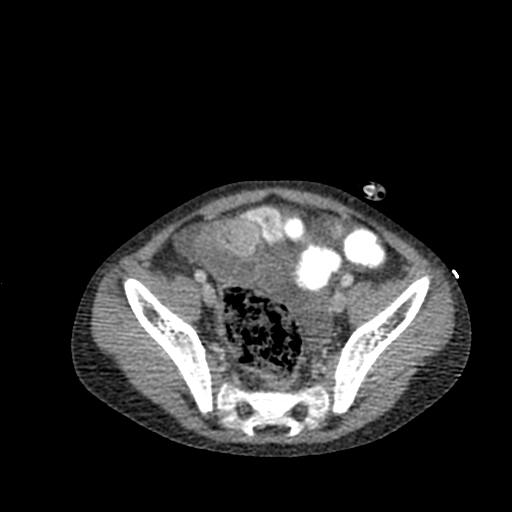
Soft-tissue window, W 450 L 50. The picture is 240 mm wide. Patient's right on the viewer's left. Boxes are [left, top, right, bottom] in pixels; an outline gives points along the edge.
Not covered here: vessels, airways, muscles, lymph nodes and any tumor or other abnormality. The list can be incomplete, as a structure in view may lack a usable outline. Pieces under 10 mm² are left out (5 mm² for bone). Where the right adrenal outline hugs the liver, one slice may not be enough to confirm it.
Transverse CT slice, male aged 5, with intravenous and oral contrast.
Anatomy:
[{"structure": "small bowel", "location": ["outline 266,205 314,208 370,227 385,247 385,265 373,272 343,265 335,272 328,287 309,291 297,284 294,268 279,257 238,257 196,265 174,248 172,236 183,226 203,220 232,218 247,209"]},
{"structure": "large bowel", "location": ["outline 234,283 248,284 278,298 297,316 305,339 305,354 301,373 293,385 274,387 262,382 242,368 226,350 218,328 217,306 220,291"]},
{"structure": "bladder", "location": ["[255, 261, 286, 289]"]},
{"structure": "bone", "location": ["outline 130,278 141,283 162,305 195,331 203,347 209,369 211,410 203,412 200,409 174,361 138,321 124,287 125,282", "outline 224,384 227,386 226,392 237,389 248,394 278,392 292,395 319,386 327,394 328,405 314,429 300,430 294,435 290,435 292,428 284,422 263,422 254,425 251,429 252,435 249,435 243,430 229,426 221,415 221,410 218,407 218,394 with a hole 239,399 248,401 258,413 246,421 238,418 233,413 232,408 with a hole 300,400 310,405 308,415 301,422 286,418 283,414", "outline 425,276 429,281 428,288 413,319 376,358 346,410 335,412 334,375 342,350 351,335 389,306 416,280"]},
{"structure": "body surface (skin)", "location": ["outline 250,180 313,181 330,185 339,192 348,192 387,214 428,246 455,274 467,304 471,326 465,366 446,393 390,434 351,449 298,457 257,457 209,451 172,441 139,425 94,396 78,377 71,353 72,327 82,294 102,262 141,229 180,204 218,186"]}]